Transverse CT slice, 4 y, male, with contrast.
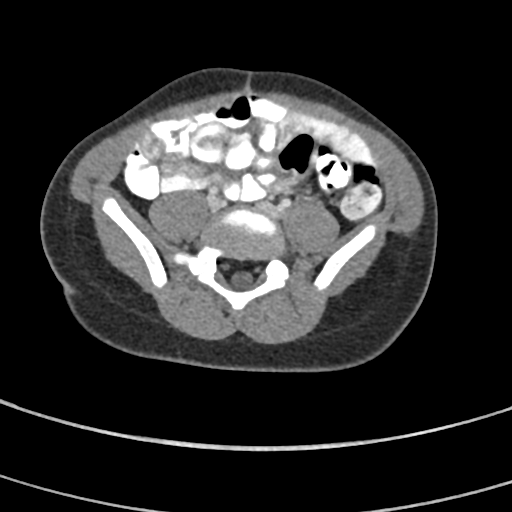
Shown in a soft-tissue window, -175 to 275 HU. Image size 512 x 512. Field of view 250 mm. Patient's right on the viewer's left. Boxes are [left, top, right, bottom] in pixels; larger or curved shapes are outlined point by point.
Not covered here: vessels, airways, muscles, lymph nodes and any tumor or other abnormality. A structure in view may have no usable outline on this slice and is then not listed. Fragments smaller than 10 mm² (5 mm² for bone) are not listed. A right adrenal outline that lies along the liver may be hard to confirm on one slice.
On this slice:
[{"structure": "small intestine", "location": ["outline 239,94 261,96 347,128 362,140 377,166 348,157 310,131 301,129 274,156 274,166 280,174 300,180 296,192 242,202 229,199 212,183 202,189 166,191 152,199 128,189 124,181 126,157 148,126 207,110"], "area": "about 36.1 cm² on this slice"},
{"structure": "large intestine", "location": ["outline 299,132 307,132 343,157 368,164 377,170 383,194 373,211 359,219 348,219 325,197 314,169 306,176 299,177 284,173 277,167 278,153"], "area": "about 11.6 cm² on this slice"},
{"structure": "skeleton", "location": ["outline 108,198 115,200 126,217 153,246 161,262 166,277 165,283 160,287 155,285 152,281 146,262 136,245 122,228 103,210 102,208 104,202", "outline 206,246 221,252 215,259 216,270 213,274 213,279 227,290 246,292 263,284 267,278 266,268 273,259 279,260 285,265 288,276 281,287 256,296 249,300 242,308 235,309 223,295 199,280 198,276 192,273 187,263 179,263 175,260 177,254 196,257", "outline 236,210 246,210 252,213 263,215 274,225 275,229 273,233 268,234 265,232 252,231 243,225 233,225 223,220 227,215", "outline 369,225 372,225 375,228 373,237 344,263 328,285 322,289 319,289 314,283 329,258"]},
{"structure": "outer skin contour", "location": ["outline 209,67 283,70 324,82 355,100 391,128 414,151 427,171 437,207 437,238 429,285 406,328 388,348 369,361 326,372 260,372 148,359 102,343 77,322 68,308 46,258 40,233 44,197 56,170 67,154 90,133 175,78"]}]